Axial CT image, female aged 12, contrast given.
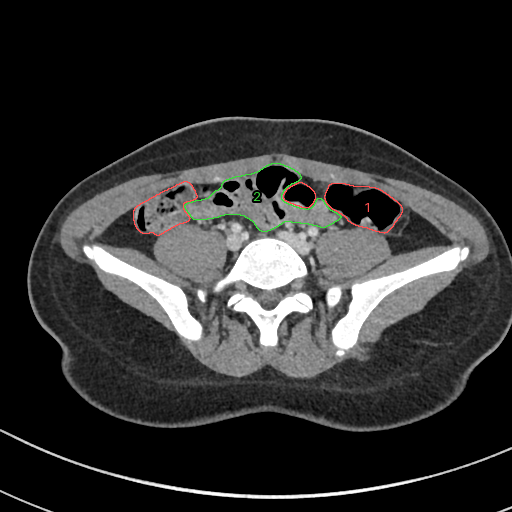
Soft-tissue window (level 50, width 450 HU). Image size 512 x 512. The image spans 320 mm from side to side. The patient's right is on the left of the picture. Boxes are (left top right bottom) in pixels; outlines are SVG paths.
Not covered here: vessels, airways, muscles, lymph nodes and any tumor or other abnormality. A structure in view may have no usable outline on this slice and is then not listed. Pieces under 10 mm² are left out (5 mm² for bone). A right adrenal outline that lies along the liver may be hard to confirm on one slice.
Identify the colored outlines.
1: large intestine
2: small intestine
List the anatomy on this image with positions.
[{"structure": "small intestine", "location": ["outline M271 163L288 166L301 176L283 191L281 198L285 202L307 209L317 198H321L341 217L325 227L285 221L270 230L261 231L243 215L225 214L193 219L185 209L186 203L207 198L224 180L256 172Z"]},
{"structure": "large intestine", "location": ["(133 181 197 235)", "(283 182 315 207)", "outline M331 183L378 188L396 200L401 205L402 212L393 226L384 233L355 225L326 203L324 195L328 185Z"]},
{"structure": "skeleton", "location": ["outline M85 246L90 248L99 247L119 260L177 286L185 295L189 314L201 326L199 338L195 340L188 339L180 334L154 297L133 281L103 270L92 258L88 257L84 251Z", "(198 290 204 301)", "outline M264 238L280 240L289 245L304 263L305 274L271 289L257 287L240 279L226 283L217 290L216 286L229 274L244 248L253 241Z", "outline M238 293L243 294L245 297H250L264 310L268 311L275 308L283 299L297 293L306 294L310 298L312 306L306 312L295 310L286 314L278 324L275 345L266 346L260 342V331L252 318L245 311L234 309L235 305L233 303L228 305L230 298Z", "(328 287 340 305)", "outline M456 247L460 250L465 247L468 249V253L453 269L422 276L387 294L364 320L355 343L344 349L341 355L336 353L340 348L333 342L332 331L348 313L354 284L409 269Z"]},
{"structure": "outer skin contour", "location": ["outline M227 116L314 118L361 128L399 146L442 173L465 189L489 213L510 244V333L480 362L461 392L446 407L419 421L377 431L340 430L272 412L253 413L200 426L165 428L141 425L105 413L71 386L63 371L60 350L36 318L28 295L30 255L45 221L70 190L96 171L170 132Z"]}]